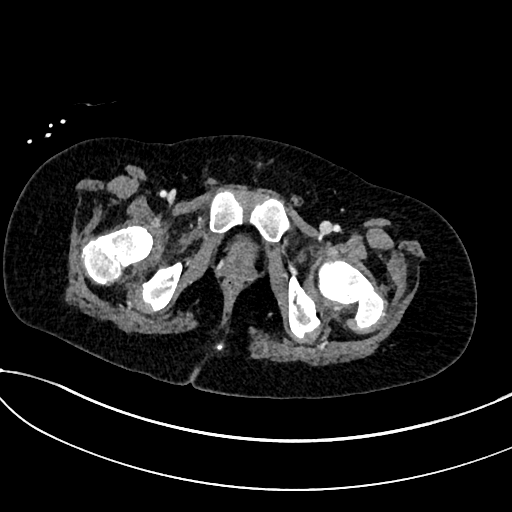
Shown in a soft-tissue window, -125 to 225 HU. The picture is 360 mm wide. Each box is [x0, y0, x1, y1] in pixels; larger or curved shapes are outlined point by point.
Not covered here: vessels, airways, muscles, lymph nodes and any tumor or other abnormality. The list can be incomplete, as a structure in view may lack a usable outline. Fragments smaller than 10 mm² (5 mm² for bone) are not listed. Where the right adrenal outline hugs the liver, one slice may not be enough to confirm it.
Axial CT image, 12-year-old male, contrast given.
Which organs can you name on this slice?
Right proximal femur, prostate, rectum, urinary bladder and left proximal femur.
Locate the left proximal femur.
Outline 337,259 346,261 362,273 382,298 381,315 371,327 359,328 356,325 357,301 353,304 340,303 328,299 320,293 318,269 324,262.
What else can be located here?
Right proximal femur: outline 130,225 143,226 152,234 154,243 150,254 145,259 126,266 116,283 112,285 96,283 85,274 82,268 81,252 83,247 93,238
Prostate: outline 226,264 246,268 253,268 255,270 255,276 252,279 243,279 222,275 220,273 220,270
Rectum: outline 226,278 244,280 244,283 237,293 231,294 228,293 223,287 223,282
Urinary bladder: outline 238,233 249,234 253,237 259,246 258,256 253,265 246,266 232,263 228,260 226,256 226,246 229,240 235,234
Other bones: outline 177,263 181,264 181,272 172,296 162,308 154,309 143,298 143,285 149,281 159,270 173,266; outline 223,192 229,192 232,194 234,199 241,208 241,222 231,226 225,231 213,231 210,228 210,213 212,203 215,197; outline 270,199 276,200 282,205 288,221 287,228 281,234 277,241 267,240 250,220 254,209 258,205 261,205; outline 293,276 299,286 313,302 315,307 315,315 319,320 319,323 311,331 305,332 302,337 298,337 291,330 289,325 288,286 290,279
Skin surface: outline 222,134 255,136 296,146 372,184 415,198 440,214 465,248 477,295 473,331 459,357 432,377 370,393 324,399 230,397 187,385 166,383 118,367 29,326 14,313 1,285 1,245 22,190 43,163 66,148 93,138 113,136 171,143